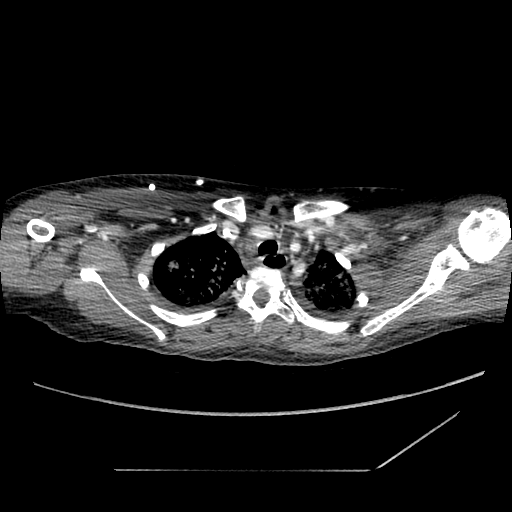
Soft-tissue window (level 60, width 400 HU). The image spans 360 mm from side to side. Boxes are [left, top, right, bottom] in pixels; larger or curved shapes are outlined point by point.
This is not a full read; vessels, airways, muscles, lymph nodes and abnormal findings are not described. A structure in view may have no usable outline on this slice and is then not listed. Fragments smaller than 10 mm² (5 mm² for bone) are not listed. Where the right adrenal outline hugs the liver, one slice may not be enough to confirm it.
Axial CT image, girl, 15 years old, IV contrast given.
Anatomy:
Right lung: outline 211,232 226,241 237,254 239,275 215,299 206,303 186,306 170,301 157,288 152,278 156,259 168,247 189,236
Spinal canal: [255, 290, 269, 303]
Esophagus: outline 272,253 284,254 288,261 287,265 282,269 272,269 263,266 261,264 261,259 264,256
Left lung: outline 321,252 330,253 341,267 342,272 346,274 352,282 354,295 351,304 348,307 321,308 317,306 311,295 311,290 305,284 309,273 308,270
Skeleton: outline 35,218 47,222 53,226 54,234 49,240 43,242 36,241 27,232 26,226 28,222 31,219; outline 87,267 95,268 95,272 101,278 109,292 124,307 138,318 160,330 163,333 164,338 161,340 155,332 145,323 132,317 122,309 112,299 103,286 94,281 83,281 79,274 82,268; [138, 273, 148, 288]; [151, 243, 164, 255]; outline 152,305 169,312 182,315 192,315 210,310 214,311 214,315 211,318 198,324 179,326 161,318 153,311 151,308; [193, 223, 214, 233]; outline 236,197 240,197 243,201 245,210 245,219 243,221 240,221 233,216 216,209 213,205 219,199 229,199; [236, 280, 241, 290]; outline 259,267 279,271 281,281 284,284 284,288 279,293 279,300 287,309 293,311 284,300 284,292 286,293 289,290 297,304 308,315 327,322 346,322 348,324 347,327 337,333 328,333 304,324 295,315 293,316 293,320 289,322 277,313 270,313 258,322 254,320 251,314 241,308 238,303 239,299 245,293 246,282 251,278 250,273 with a hole 259,281 268,287 270,294 269,301 263,308 259,308 251,297 260,286 257,283; outline 304,200 335,201 344,204 346,208 335,214 323,214 318,217 305,218 298,222 295,222 294,207; [335, 253, 350, 269]; [357, 292, 367, 306]; outline 449,244 451,244 466,260 469,265 468,269 455,268 449,273 440,290 413,304 408,309 385,323 378,330 364,335 361,330 370,320 399,305 421,287 427,277 434,257; outline 487,208 498,210 506,216 508,220 509,237 496,255 489,261 481,263 473,260 464,252 459,243 458,228 472,210 482,212
Outer skin contour: outline 114,174 183,174 281,188 375,186 489,190 501,196 510,215 510,296 497,321 460,327 378,355 300,367 253,361 206,361 128,345 76,341 35,319 9,310 2,298 0,280 1,217 9,200 38,186